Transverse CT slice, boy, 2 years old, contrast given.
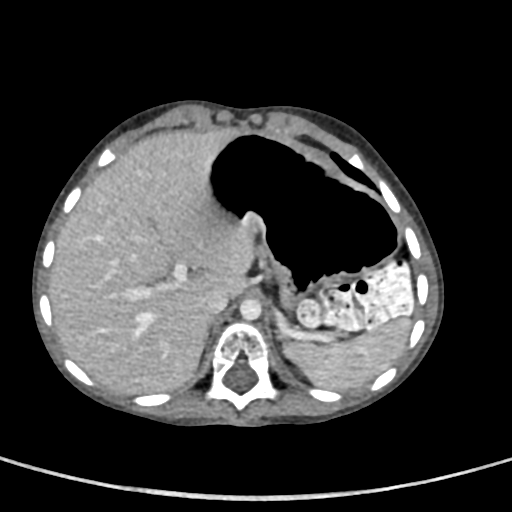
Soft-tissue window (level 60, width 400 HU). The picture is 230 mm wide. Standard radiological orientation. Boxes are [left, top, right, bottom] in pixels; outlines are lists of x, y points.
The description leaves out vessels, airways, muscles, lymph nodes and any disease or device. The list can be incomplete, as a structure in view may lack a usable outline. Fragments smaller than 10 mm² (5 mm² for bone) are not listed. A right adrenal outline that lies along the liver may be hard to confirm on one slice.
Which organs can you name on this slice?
Liver, stomach, vertebral canal, spleen and large bowel.
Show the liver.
Outline 231,127 241,130 230,136 211,156 205,188 222,215 253,234 255,252 245,273 248,284 238,295 219,292 207,299 209,320 203,345 194,372 181,386 146,395 131,395 108,387 82,371 64,352 56,336 49,286 60,231 91,183 139,140 161,132 212,132; area 76.0 cm².
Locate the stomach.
Outline 249,131 283,138 374,193 399,226 400,244 396,253 368,271 345,277 305,296 293,311 283,307 271,258 259,238 249,228 225,215 208,193 208,171 215,154 232,137; area 39.7 cm².
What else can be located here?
- Vertebral canal: [223, 364, 257, 392]
- Spleen: outline 400,316 412,321 407,345 401,356 379,376 349,391 331,391 314,385 282,351 285,342 321,346 349,340; area 10.8 cm²
- Large bowel: outline 399,252 406,254 411,265 414,307 410,315 398,315 365,332 345,331 332,326 309,328 299,322 296,317 297,306 303,299 336,282 369,272; area 11.7 cm²
- Bone: [40, 297, 50, 323]; [44, 243, 53, 265]; [65, 190, 79, 210]; [66, 362, 89, 383]; [99, 151, 113, 164]; [137, 394, 167, 405]; outline 234,324 249,325 259,333 267,351 267,375 274,390 271,397 252,399 241,408 228,399 212,397 209,394 214,379 214,351 226,329 with a hole 244,355 248,358 259,379 248,392 238,395 222,383 222,377 230,366 233,357; [312, 390, 338, 401]; [350, 156, 361, 167]; [373, 369, 394, 389]; [380, 184, 399, 210]; [406, 230, 419, 256]; [410, 321, 423, 344]; [418, 276, 427, 301]
- Body surface (skin): outline 184,100 242,108 293,106 329,115 361,134 404,186 433,241 441,267 444,301 441,320 428,350 413,371 390,392 361,409 316,423 263,427 183,426 137,417 103,405 77,389 57,368 38,331 32,305 34,258 49,212 72,173 107,133 144,110